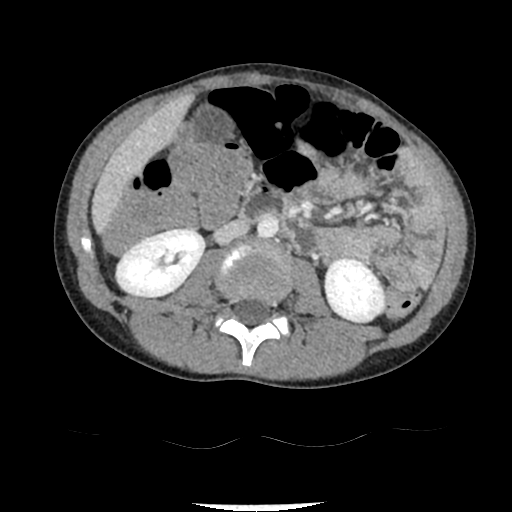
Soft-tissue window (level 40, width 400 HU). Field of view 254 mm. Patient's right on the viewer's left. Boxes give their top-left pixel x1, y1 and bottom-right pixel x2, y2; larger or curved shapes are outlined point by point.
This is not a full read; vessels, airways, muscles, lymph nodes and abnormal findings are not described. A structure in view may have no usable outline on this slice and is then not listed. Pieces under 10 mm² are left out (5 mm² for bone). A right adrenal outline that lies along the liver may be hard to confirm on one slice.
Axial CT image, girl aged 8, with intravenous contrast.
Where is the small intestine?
Outline [340, 107, 368, 112, 390, 125, 409, 146, 435, 185, 444, 211, 445, 239, 439, 267, 425, 291, 417, 287, 399, 289, 371, 264, 356, 257, 340, 255, 324, 265, 320, 256, 321, 238, 316, 226, 381, 223, 402, 230, 408, 223, 409, 213, 401, 200, 359, 196, 337, 201, 311, 197, 294, 207, 284, 193, 260, 175, 261, 162, 288, 150, 298, 138, 328, 158, 336, 158, 346, 151, 349, 144, 332, 122].
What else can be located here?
Spinal canal: x1=234 y1=298 x2=269 y2=325
Liver: outline [188, 93, 195, 94, 188, 111, 167, 140, 131, 174, 116, 205, 101, 230, 96, 233, 91, 219, 91, 204, 98, 179, 109, 155, 142, 122, 170, 102]
Gallbladder: x1=191 y1=105 x2=231 y2=142
Duodenum: outline [260, 184, 269, 186, 277, 194, 285, 198, 287, 202, 286, 214, 289, 217, 303, 217, 310, 222, 319, 238, 319, 247, 316, 251, 308, 255, 297, 253, 284, 235, 280, 220, 274, 214, 268, 214, 253, 223, 242, 219, 238, 215, 245, 197, 253, 188]
Large intestine: outline [282, 82, 304, 86, 310, 94, 309, 106, 294, 123, 293, 144, 256, 164, 253, 182, 228, 220, 210, 230, 180, 226, 150, 233, 129, 246, 119, 257, 104, 249, 100, 234, 131, 177, 183, 123, 188, 120, 189, 137, 200, 144, 220, 143, 231, 133, 233, 123, 230, 115, 223, 108, 206, 101, 208, 90, 236, 85, 271, 89]; outline [320, 101, 332, 102, 337, 106, 337, 110, 331, 119, 331, 124, 342, 135, 347, 147, 336, 156, 326, 155, 299, 135, 300, 130, 313, 118, 315, 105]; x1=385 y1=286 x2=423 y2=321
Right kidney: outline [180, 228, 196, 231, 205, 241, 201, 257, 185, 280, 173, 291, 156, 297, 141, 297, 124, 291, 115, 279, 116, 266, 124, 253, 149, 236]
Left kidney: outline [341, 257, 353, 258, 364, 263, 383, 288, 384, 311, 370, 321, 359, 323, 346, 319, 337, 314, 328, 304, 324, 289, 325, 273, 328, 265]
Bones: x1=82 y1=238 x2=90 y2=249; outline [282, 317, 286, 320, 287, 332, 280, 332, 278, 338, 266, 338, 262, 340, 256, 347, 251, 359, 251, 363, 249, 365, 244, 365, 242, 363, 243, 351, 242, 345, 239, 340, 235, 336, 221, 331, 220, 323, 218, 325, 216, 324, 219, 319, 221, 319, 222, 323, 229, 319, 234, 319, 242, 324, 250, 332, 258, 326, 266, 324, 268, 322, 274, 325, 275, 324, 273, 320]; x1=224 y1=250 x2=239 y2=268
Skin surface: outline [253, 63, 316, 70, 363, 88, 422, 131, 445, 155, 465, 188, 474, 219, 475, 252, 463, 300, 449, 324, 427, 348, 391, 371, 348, 384, 318, 388, 277, 387, 241, 380, 183, 379, 138, 363, 107, 345, 82, 321, 64, 290, 54, 254, 54, 219, 64, 176, 85, 137, 113, 110, 140, 94, 209, 70]